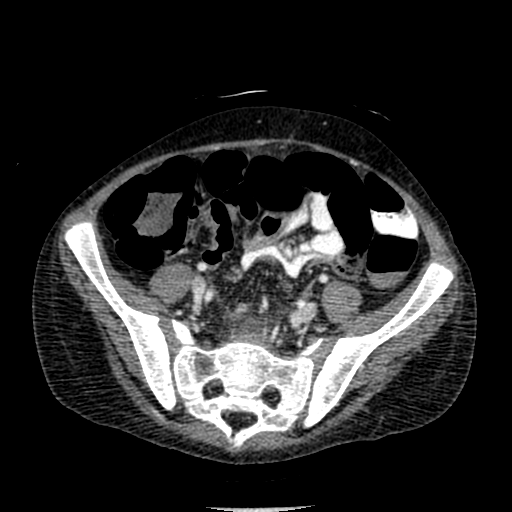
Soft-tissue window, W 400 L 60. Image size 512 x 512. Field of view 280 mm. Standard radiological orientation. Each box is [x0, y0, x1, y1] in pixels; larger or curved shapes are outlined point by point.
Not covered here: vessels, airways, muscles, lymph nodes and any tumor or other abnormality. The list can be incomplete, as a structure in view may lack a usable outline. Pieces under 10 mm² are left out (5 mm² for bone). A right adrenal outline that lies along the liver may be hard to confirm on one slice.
Axial CT image, 12 y, male, IV and oral contrast given.
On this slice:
Small intestine: outline 308,192 321,192 324,195 325,207 343,250 347,254 360,254 363,257 359,277 343,277 328,264 307,261 293,279 279,260 260,255 251,262 239,280 229,279 229,272 243,253 245,230 266,212 294,210; [370, 205, 418, 239]
Large intestine: outline 223,148 235,148 248,158 263,154 278,160 293,152 326,152 378,174 404,205 389,211 371,207 374,230 384,236 413,239 419,244 415,260 404,279 388,289 371,285 363,256 349,247 330,209 327,194 319,188 304,191 298,203 289,208 266,209 243,226 239,247 219,274 219,292 205,304 193,294 194,267 188,260 169,260 150,272 140,271 122,261 117,254 114,235 102,218 108,197 130,177 145,175 172,156 190,157
Bones: outline 80,223 91,224 107,278 122,300 132,309 159,319 157,325 167,345 171,385 175,397 175,403 169,409 163,406 149,386 123,320 85,272 65,238 67,231; outline 172,320 188,329 192,346 206,352 240,342 261,346 282,360 295,361 304,357 302,352 321,339 320,344 305,356 311,360 313,368 308,396 295,414 296,418 284,430 259,431 235,445 236,434 258,421 256,413 233,403 235,409 223,408 220,417 231,429 228,436 214,423 192,414 186,404 190,400 181,395 176,385 174,361 185,345 177,337 with a hole 214,377 223,381 230,395 205,401 201,387 with a hole 269,383 279,388 282,394 282,400 274,410 252,398; outline 432,263 443,266 453,276 442,293 407,327 376,346 355,371 336,403 318,421 305,425 314,382 337,341 344,337 367,335 381,328 407,303
Skin surface: outline 246,105 314,110 361,125 400,159 445,218 473,281 476,331 465,383 451,406 433,421 403,433 339,445 295,459 236,465 174,451 100,425 70,410 52,393 42,371 34,339 32,289 38,256 58,216 88,186 166,134 214,112